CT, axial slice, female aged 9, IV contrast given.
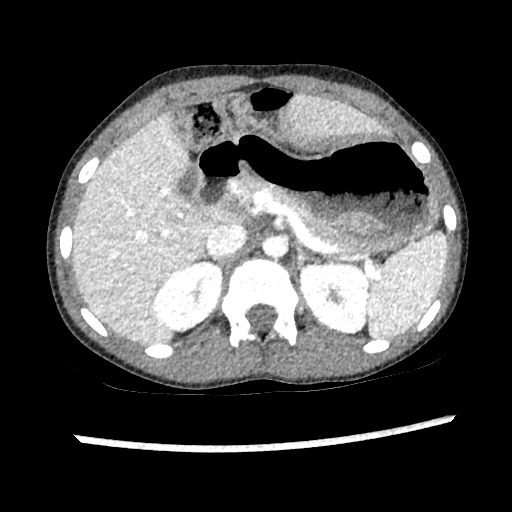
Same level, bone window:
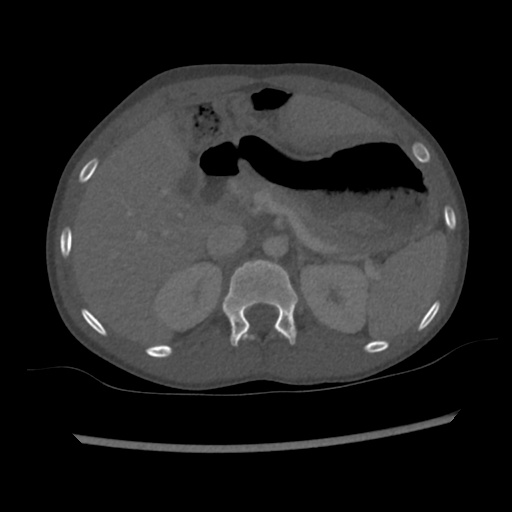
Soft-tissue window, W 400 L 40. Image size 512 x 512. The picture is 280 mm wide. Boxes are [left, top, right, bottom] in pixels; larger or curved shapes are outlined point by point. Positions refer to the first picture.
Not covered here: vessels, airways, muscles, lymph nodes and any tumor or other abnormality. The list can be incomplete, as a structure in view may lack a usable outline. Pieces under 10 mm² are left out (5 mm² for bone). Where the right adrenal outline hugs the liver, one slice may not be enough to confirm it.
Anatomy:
[{"structure": "spinal canal", "location": ["outline 258,303 268,304 273,307 277,312 277,316 274,323 269,328 260,331 255,329 246,318 248,310 253,305"]},
{"structure": "liver", "location": ["outline 161,114 169,118 186,151 186,162 172,183 175,195 184,202 219,208 237,218 216,225 207,235 203,255 177,268 158,285 151,301 151,314 173,335 163,343 142,344 112,330 84,301 74,274 72,234 79,204 96,171 119,145", "outline 301,93 328,98 356,108 387,127 393,136 350,139 316,149 298,145 287,136 282,116 290,101"]},
{"structure": "gallbladder", "location": ["outline 189,164 193,164 198,169 200,173 200,183 195,195 191,199 185,200 175,192 173,185 176,178 184,167"]},
{"structure": "spleen", "location": ["outline 437,230 444,234 448,249 443,279 434,300 419,320 406,331 384,339 372,338 368,332 367,316 371,284 381,275 384,263 393,253"]},
{"structure": "stomach", "location": ["outline 242,131 262,134 288,151 301,155 318,154 362,139 396,139 429,174 438,196 439,222 427,233 393,248 345,233 323,220 297,196 250,174 234,142 235,134"]},
{"structure": "pancreas", "location": ["outline 244,174 256,180 266,182 293,196 324,223 343,234 372,245 375,251 372,254 366,255 347,251 335,243 323,242 306,227 301,217 290,206 276,200 265,188 256,191 246,201 233,197 231,194 231,185"]},
{"structure": "duodenum", "location": ["outline 228,138 231,138 237,157 245,171 230,183 227,198 220,205 195,201 194,199 200,189 203,177 197,163 198,156 208,146"]},
{"structure": "large intestine", "location": ["outline 262,86 295,92 283,108 280,122 286,138 305,151 290,148 260,131 250,129 241,129 218,139 196,154 188,151 168,115 170,110 203,97"]},
{"structure": "left adrenal gland", "location": ["[295, 245, 315, 269]"]},
{"structure": "right kidney", "location": ["outline 198,262 211,262 217,265 221,271 221,290 215,306 204,319 187,329 175,330 163,326 157,321 153,312 154,299 158,289 175,272"]},
{"structure": "left kidney", "location": ["outline 328,263 353,264 360,267 365,274 366,318 362,328 356,332 339,331 323,323 312,312 302,294 301,268"]},
{"structure": "skeleton", "location": ["[59, 227, 72, 257]", "[78, 158, 98, 183]", "[81, 308, 106, 335]", "[145, 343, 172, 358]", "outline 255,259 276,261 288,273 289,281 298,297 293,313 296,330 293,344 281,336 273,326 278,316 276,308 262,302 253,304 244,313 250,325 247,332 254,338 240,339 236,346 230,342 231,325 222,310 223,298 228,292 230,278 235,269 244,262", "[363, 340, 388, 353]", "[412, 142, 430, 163]", "[417, 300, 440, 330]", "[443, 205, 456, 229]"]},
{"structure": "outer skin contour", "location": ["outline 208,64 320,64 350,70 381,87 436,141 455,175 465,205 467,257 459,295 451,313 439,330 411,355 383,371 354,381 314,385 251,381 215,389 181,389 148,381 118,367 86,347 67,327 50,286 46,242 54,197 69,160 93,129 142,84 169,70"]}]